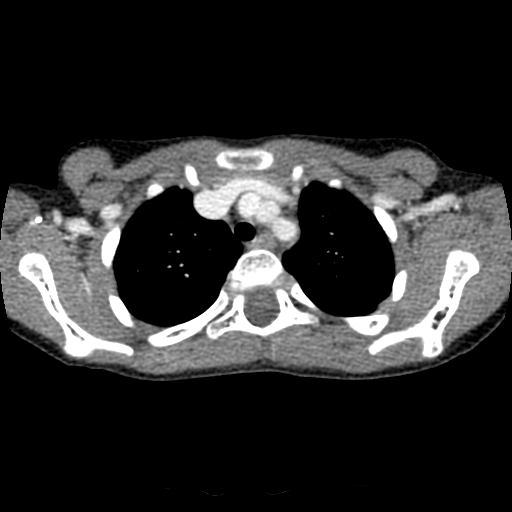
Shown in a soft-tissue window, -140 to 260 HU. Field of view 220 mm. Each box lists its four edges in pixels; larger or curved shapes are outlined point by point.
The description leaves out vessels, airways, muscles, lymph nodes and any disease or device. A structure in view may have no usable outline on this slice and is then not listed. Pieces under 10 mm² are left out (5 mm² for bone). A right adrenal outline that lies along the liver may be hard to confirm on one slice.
Transverse CT slice, 5 y, male, IV and oral contrast given.
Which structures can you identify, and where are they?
[{"structure": "right lung", "location": ["outline (173, 188) (189, 194) (191, 206) (201, 218) (225, 224) (238, 241) (240, 252) (208, 307) (184, 321) (159, 324) (138, 317) (126, 305) (119, 289) (115, 259) (126, 227) (139, 209)"], "area": "21.8 cm²"},
{"structure": "spinal canal", "location": ["left=245, top=290, right=278, bottom=322"]},
{"structure": "esophagus", "location": ["left=255, top=234, right=273, bottom=246"]},
{"structure": "left lung", "location": ["outline (312, 184) (351, 197) (372, 216) (385, 237) (392, 262) (391, 283) (386, 295) (365, 313) (340, 314) (324, 309) (307, 295) (284, 264) (285, 255) (300, 242) (300, 200)"], "area": "18.4 cm²"},
{"structure": "bones", "location": ["outline (33, 252) (41, 254) (46, 259) (52, 272) (58, 300) (67, 316) (84, 331) (96, 338) (128, 346) (132, 350) (130, 355) (113, 350) (95, 348) (86, 355) (76, 356) (65, 350) (66, 336) (63, 328) (46, 308) (36, 286) (23, 276) (18, 269) (20, 260) (27, 253)", "left=101, top=226, right=119, bottom=266", "left=109, top=295, right=132, bottom=326", "left=148, top=184, right=161, bottom=195", "outline (222, 290) (228, 297) (227, 303) (223, 309) (210, 319) (198, 331) (173, 344) (156, 346) (149, 341) (148, 339) (150, 336) (165, 329) (188, 322) (205, 312) (218, 299)", "left=186, top=166, right=198, bottom=185", "outline (278, 289) (283, 290) (287, 294) (292, 305) (298, 311) (310, 315) (311, 322) (295, 323) (266, 335) (242, 330) (228, 330) (215, 338) (208, 335) (208, 326) (232, 308) (234, 298) (238, 295) (243, 296) (243, 314) (253, 326) (264, 328) (269, 325) (280, 312) (280, 306) (276, 295)", "left=216, top=151, right=272, bottom=169", "left=231, top=249, right=281, bottom=289", "left=291, top=283, right=313, bottom=307", "left=292, top=166, right=302, bottom=179", "left=330, top=180, right=339, bottom=185", "left=346, top=314, right=388, bottom=335", "outline (455, 250) (472, 254) (478, 262) (479, 269) (464, 284) (458, 306) (443, 328) (441, 350) (435, 355) (425, 356) (422, 353) (422, 338) (414, 336) (387, 345) (372, 354) (368, 349) (376, 340) (386, 334) (403, 331) (419, 323) (436, 304) (440, 298) (439, 291) (446, 261) (450, 252)", "left=374, top=207, right=397, bottom=241", "left=392, top=270, right=406, bottom=301"]},
{"structure": "skin surface", "location": ["outline (272, 134) (404, 138) (427, 147) (456, 167) (492, 179) (510, 206) (507, 211) (511, 229) (510, 304) (492, 332) (469, 351) (441, 365) (393, 377) (339, 380) (262, 372) (150, 381) (64, 363) (36, 348) (15, 331) (1, 305) (0, 229) (4, 211) (1, 206) (16, 187) (49, 180) (64, 155) (88, 140)"]}]